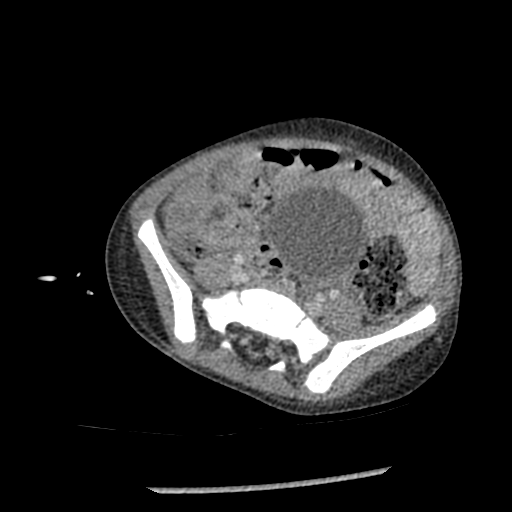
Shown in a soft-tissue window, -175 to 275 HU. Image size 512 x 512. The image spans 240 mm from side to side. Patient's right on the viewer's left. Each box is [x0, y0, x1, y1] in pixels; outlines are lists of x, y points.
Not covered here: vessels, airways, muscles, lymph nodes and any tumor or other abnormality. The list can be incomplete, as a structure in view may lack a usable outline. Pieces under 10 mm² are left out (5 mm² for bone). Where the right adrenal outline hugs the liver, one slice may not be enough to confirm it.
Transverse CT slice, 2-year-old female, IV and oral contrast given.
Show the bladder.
Outline 309,189 327,189 346,194 357,205 360,216 359,240 350,262 335,272 319,277 307,276 292,267 282,257 274,237 274,222 283,202 293,194.
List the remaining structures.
- Bone: outline 149,219 153,223 157,239 169,263 191,292 191,310 195,330 195,337 192,341 183,342 175,335 174,306 171,292 159,265 147,246 138,236 139,229 143,223; outline 252,288 264,288 289,298 305,314 302,318 309,318 327,336 327,344 303,362 298,347 291,339 273,337 238,321 228,322 222,331 214,329 208,320 208,312 202,305 204,299 220,298 231,291 237,293 238,299 244,289; [223, 341, 230, 347]; [270, 362, 284, 370]; outline 428,305 431,305 434,309 435,320 427,326 379,344 360,354 334,378 329,387 323,392 313,392 305,384 310,372 328,357 333,347 339,342 381,334 408,320
- Body surface (skin): outline 302,117 328,118 359,126 386,138 410,155 432,181 447,208 457,236 462,265 455,334 438,369 421,386 394,401 317,416 297,415 267,405 212,381 161,352 139,335 120,311 110,290 105,266 106,244 112,224 126,200 144,182 210,144 264,124